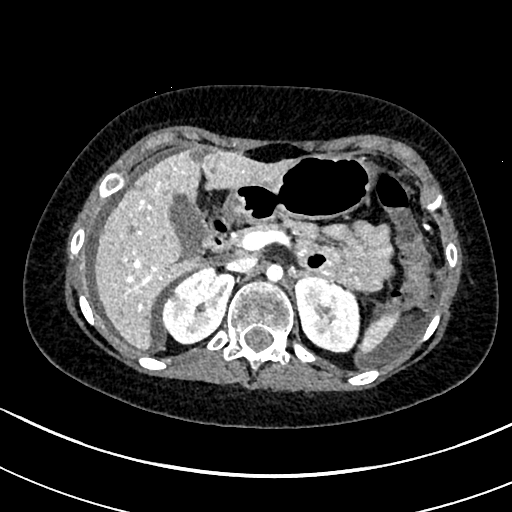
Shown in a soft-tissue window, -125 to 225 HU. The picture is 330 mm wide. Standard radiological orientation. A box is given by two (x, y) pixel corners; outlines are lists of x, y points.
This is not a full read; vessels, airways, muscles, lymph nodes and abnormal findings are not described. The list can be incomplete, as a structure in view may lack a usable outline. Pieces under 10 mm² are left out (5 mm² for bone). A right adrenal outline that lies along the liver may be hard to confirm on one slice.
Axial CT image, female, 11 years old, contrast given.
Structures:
- Liver: outline (198, 146) (227, 150) (262, 163) (294, 161) (271, 185) (245, 183) (206, 189) (201, 178) (195, 201) (184, 191) (172, 194) (166, 216) (179, 243) (179, 258) (190, 262) (199, 256) (204, 265) (179, 275) (157, 294) (149, 318) (151, 344) (142, 350) (119, 333) (101, 302) (96, 282) (100, 235) (118, 202) (146, 171) (167, 158)
- Right kidney: outline (205, 268) (213, 268) (218, 276) (222, 274) (233, 276) (233, 286) (218, 326) (209, 335) (196, 342) (181, 343) (169, 333) (164, 325) (164, 306) (167, 300) (174, 296) (175, 288) (182, 281)
- Gallbladder: (167, 193)-(206, 260)
- Duodenum: (206, 215)-(230, 252); (297, 245)-(339, 275)
- Stomach: outline (307, 155) (349, 155) (365, 162) (372, 173) (372, 187) (365, 201) (337, 217) (317, 220) (299, 220) (279, 210) (269, 223) (239, 225) (222, 214) (222, 206) (232, 188) (247, 184) (271, 187) (297, 159)
- Pancreas: outline (266, 224) (279, 224) (286, 229) (285, 231) (280, 231) (276, 229) (254, 230) (247, 233) (244, 236) (240, 247) (237, 244) (237, 234) (240, 230)
- Spinal canal: (246, 327)-(271, 350)
- Small intestine: outline (286, 219) (316, 223) (320, 226) (339, 223) (350, 228) (354, 221) (360, 219) (372, 225) (388, 223) (391, 230) (389, 240) (394, 252) (391, 262) (395, 275) (391, 279) (384, 279) (382, 286) (373, 291) (348, 287) (335, 281) (330, 277) (341, 266) (340, 253) (322, 243) (308, 243) (294, 250) (297, 239) (283, 223)
- Left adrenal gland: (293, 270)-(305, 278)
- Left kidney: outline (307, 277) (322, 278) (349, 291) (355, 298) (359, 311) (359, 327) (355, 342) (347, 351) (336, 352) (322, 348) (304, 333) (300, 322) (295, 286) (300, 279)
- Spleen: outline (387, 314) (395, 314) (397, 316) (395, 324) (378, 344) (369, 351) (363, 353) (361, 351) (361, 343) (366, 330) (373, 322)
- Large intestine: outline (383, 173) (396, 177) (407, 188) (411, 211) (421, 232) (423, 243) (430, 252) (430, 284) (438, 297) (436, 305) (430, 310) (414, 307) (399, 311) (388, 301) (389, 293) (402, 285) (404, 269) (398, 260) (396, 229) (374, 192) (374, 181)
- Bones: (70, 229)-(84, 253); (80, 296)-(94, 323); (100, 172)-(123, 197); (139, 357)-(165, 369); (207, 331)-(227, 349); outline (256, 282) (278, 288) (288, 300) (293, 316) (284, 348) (289, 355) (288, 363) (283, 364) (279, 360) (268, 359) (254, 370) (245, 356) (226, 359) (224, 349) (230, 343) (228, 334) (230, 304) (244, 286) with a hole (254, 325) (262, 326) (274, 337) (272, 344) (260, 352) (251, 349) (243, 339) (244, 334); (295, 344)-(314, 361); (349, 371)-(378, 385); (423, 316)-(439, 339); (428, 196)-(441, 209); (446, 244)-(457, 266)
- Skin surface: outline (214, 84) (305, 86) (372, 96) (415, 114) (450, 144) (465, 167) (479, 202) (493, 252) (499, 299) (497, 325) (489, 351) (464, 381) (437, 397) (372, 419) (303, 429) (248, 429) (192, 423) (143, 411) (72, 379) (46, 358) (28, 329) (22, 286) (32, 236) (61, 179) (86, 145) (128, 108) (165, 92)